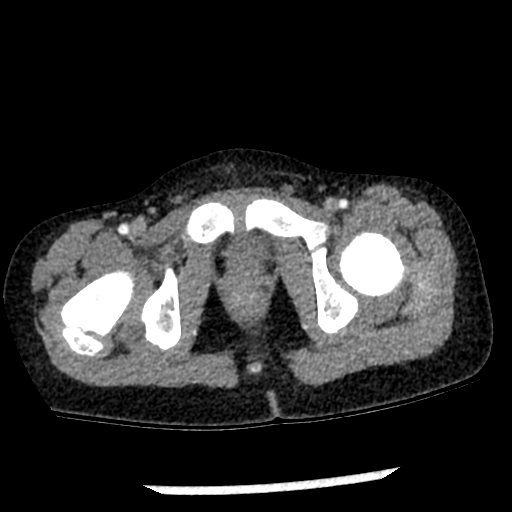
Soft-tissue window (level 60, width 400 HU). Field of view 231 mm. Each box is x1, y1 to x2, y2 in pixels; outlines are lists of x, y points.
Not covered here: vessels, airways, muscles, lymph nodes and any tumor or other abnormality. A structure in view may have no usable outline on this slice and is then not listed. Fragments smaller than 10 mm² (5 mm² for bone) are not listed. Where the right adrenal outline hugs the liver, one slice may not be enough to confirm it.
CT, axial slice, 4 y, male, IV contrast given.
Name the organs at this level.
Urinary bladder, rectum, prostate, right proximal femur and left proximal femur.
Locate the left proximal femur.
Outline [362, 233, 376, 233, 386, 237, 393, 244, 399, 256, 402, 266, 401, 276, 397, 284, 386, 293, 378, 295, 362, 293, 349, 284, 342, 275, 341, 259, 343, 252, 349, 243].
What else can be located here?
- Urinary bladder: x1=226 y1=235 x2=271 y2=272
- Rectum: x1=226 y1=290 x2=266 y2=321
- Prostate: x1=222 y1=272 x2=266 y2=289
- Right proximal femur: outline [121, 269, 129, 272, 133, 277, 133, 288, 125, 308, 105, 335, 101, 336, 92, 331, 88, 333, 101, 343, 100, 349, 92, 355, 78, 353, 69, 346, 62, 334, 66, 327, 61, 315, 64, 305, 94, 281]
- Other bones: x1=141 y1=268 x2=180 y2=349; x1=187 y1=202 x2=234 y2=243; outline [258, 199, 279, 202, 303, 218, 322, 223, 326, 227, 324, 241, 313, 249, 309, 249, 305, 239, 301, 235, 288, 237, 279, 236, 257, 226, 248, 229, 245, 222, 246, 208]; outline [320, 248, 325, 248, 326, 250, 325, 259, 328, 272, 341, 288, 356, 299, 358, 305, 353, 317, 343, 327, 333, 333, 324, 331, 318, 325, 317, 321, 318, 308, 312, 275, 312, 253]
- Outer skin contour: outline [235, 148, 276, 152, 341, 172, 412, 177, 446, 193, 469, 225, 487, 289, 492, 339, 481, 367, 463, 381, 405, 401, 325, 419, 282, 420, 254, 427, 190, 429, 129, 423, 73, 415, 51, 405, 24, 362, 1, 300, 1, 280, 19, 243, 33, 228, 53, 216, 126, 198, 185, 162]